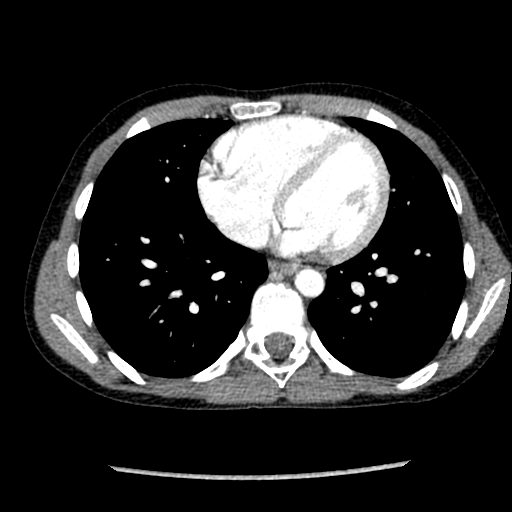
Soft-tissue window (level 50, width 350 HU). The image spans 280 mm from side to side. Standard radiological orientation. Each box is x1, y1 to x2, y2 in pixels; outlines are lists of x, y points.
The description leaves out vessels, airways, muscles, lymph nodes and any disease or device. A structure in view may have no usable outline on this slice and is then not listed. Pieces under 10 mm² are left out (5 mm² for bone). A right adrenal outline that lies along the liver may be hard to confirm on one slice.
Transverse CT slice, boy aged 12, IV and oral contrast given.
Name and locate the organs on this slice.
| Organ or tissue | Where |
|---|---|
| Right lung | outline [200, 119, 230, 123, 208, 145, 197, 166, 195, 188, 203, 213, 228, 240, 263, 257, 267, 275, 253, 289, 247, 315, 235, 338, 213, 362, 188, 375, 153, 375, 124, 359, 103, 336, 94, 320, 80, 277, 82, 224, 100, 174, 127, 140, 163, 124] with a hole [142, 257, 154, 260, 158, 267, 155, 270, 144, 267, 139, 262] with a hole [219, 269, 226, 275, 214, 282, 209, 277] with a hole [146, 277, 152, 283, 142, 288, 138, 283] with a hole [178, 288, 183, 290, 183, 295, 169, 300, 168, 293] with a hole [192, 300, 200, 306, 197, 314, 187, 310, 187, 304] |
| Heart | outline [280, 115, 313, 116, 351, 128, 367, 138, 383, 160, 388, 180, 383, 218, 368, 242, 343, 261, 308, 262, 253, 249, 224, 234, 202, 205, 198, 175, 202, 160, 213, 143, 241, 124] |
| Spinal canal | x1=267 y1=334 x2=291 y2=357 |
| Esophagus | x1=270 y1=260 x2=289 y2=271 |
| Left lung | outline [353, 118, 390, 128, 420, 150, 443, 183, 459, 230, 463, 291, 451, 326, 431, 358, 403, 375, 368, 373, 342, 362, 327, 349, 308, 316, 310, 305, 328, 285, 328, 271, 370, 246, 384, 222, 390, 196, 396, 190, 390, 182, 392, 175, 380, 148, 349, 121] with a hole [380, 265, 386, 265, 400, 279, 388, 286, 383, 278, 367, 275, 368, 271] with a hole [353, 279, 358, 279, 365, 286, 364, 297, 358, 298, 349, 289, 349, 282] with a hole [368, 298, 378, 301, 374, 310, 368, 306] with a hole [356, 303, 363, 305, 362, 310, 351, 314, 349, 309] |
| Skeleton | outline [53, 314, 65, 320, 77, 332, 96, 356, 96, 361, 91, 362, 67, 338, 52, 319]; x1=67 y1=244 x2=78 y2=276; x1=75 y1=184 x2=92 y2=218; x1=76 y1=292 x2=91 y2=324; outline [109, 352, 114, 353, 131, 366, 144, 382, 137, 383, 120, 371, 111, 361, 108, 355]; x1=127 y1=118 x2=149 y2=136; outline [240, 331, 243, 334, 245, 344, 237, 353, 227, 361, 224, 371, 211, 379, 204, 381, 195, 381, 193, 378, 197, 374, 212, 365, 235, 341]; x1=231 y1=100 x2=280 y2=118; outline [271, 283, 282, 284, 299, 297, 303, 311, 300, 324, 307, 333, 305, 345, 309, 350, 304, 361, 282, 387, 245, 356, 250, 342, 247, 332, 253, 325, 251, 322, 254, 296, 261, 287] with a hole [272, 331, 283, 331, 294, 336, 295, 345, 290, 356, 296, 360, 291, 365, 268, 367, 262, 362, 263, 359, 269, 357, 263, 345, 264, 337]; outline [312, 332, 315, 333, 323, 347, 337, 361, 351, 371, 350, 374, 344, 374, 331, 370, 312, 346, 310, 342, 310, 336]; x1=367 y1=109 x2=395 y2=127; outline [433, 363, 437, 364, 435, 371, 422, 384, 407, 389, 402, 389, 398, 387, 399, 384, 413, 374]; x1=444 y1=175 x2=461 y2=213; x1=452 y1=302 x2=467 y2=338; x1=464 y1=244 x2=474 y2=277; outline [502, 279, 503, 285, 493, 305, 485, 315, 472, 336, 468, 337, 466, 335, 466, 332, 477, 317, 486, 293, 497, 282] |
| Outer skin contour | outline [306, 82, 366, 86, 413, 104, 448, 134, 477, 174, 510, 234, 511, 242, 510, 301, 493, 349, 482, 366, 450, 392, 419, 403, 346, 409, 189, 410, 115, 401, 78, 385, 50, 365, 37, 350, 26, 326, 23, 308, 26, 275, 38, 231, 54, 191, 72, 155, 90, 130, 123, 101, 162, 86, 202, 83, 260, 89] |